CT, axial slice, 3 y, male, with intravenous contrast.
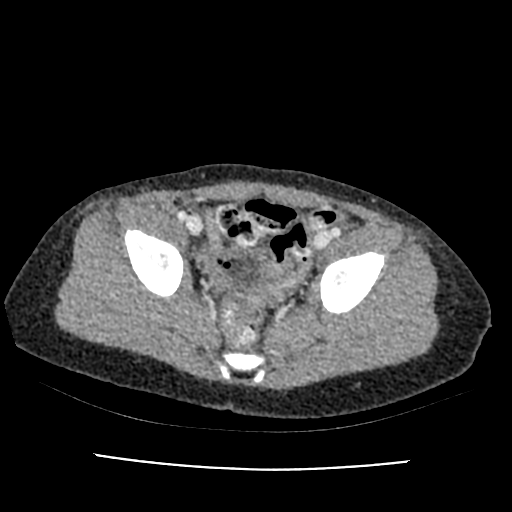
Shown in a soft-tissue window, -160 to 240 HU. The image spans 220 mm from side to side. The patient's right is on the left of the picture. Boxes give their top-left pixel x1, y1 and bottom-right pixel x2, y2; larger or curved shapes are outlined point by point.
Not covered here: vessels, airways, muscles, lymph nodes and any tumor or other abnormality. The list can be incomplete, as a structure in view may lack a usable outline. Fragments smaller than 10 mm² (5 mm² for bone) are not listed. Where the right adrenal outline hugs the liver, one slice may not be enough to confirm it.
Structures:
| Label | Position |
|---|---|
| Small intestine | outline [202, 206, 212, 208, 218, 231, 237, 249, 252, 249, 264, 237, 286, 231, 305, 216, 314, 234, 311, 245, 316, 256, 305, 279, 289, 299, 270, 308, 264, 298, 254, 292, 229, 288, 215, 297, 212, 295, 209, 284, 194, 267, 191, 257, 193, 244, 205, 235, 200, 212] with a hole [236, 255, 246, 255, 257, 262, 260, 277, 253, 284, 242, 286, 223, 275, 223, 261]; 11.4 cm² |
| Large intestine | outline [256, 197, 265, 197, 272, 202, 292, 206, 299, 215, 285, 229, 265, 234, 252, 247, 233, 245, 218, 227, 215, 215, 216, 208, 223, 203, 239, 203]; x1=309 y1=206 x2=346 y2=229; 6.5 cm² |
| Rectum | x1=219 y1=291 x2=264 y2=348; 3.8 cm² |
| Urinary bladder | x1=223 y1=257 x2=258 y2=284; 1.5 cm² |
| Bones | outline [135, 229, 172, 245, 178, 251, 183, 263, 182, 276, 179, 285, 171, 295, 161, 296, 149, 290, 134, 271, 125, 244, 125, 235, 128, 230]; x1=220 y1=366 x2=229 y2=377; x1=225 y1=353 x2=262 y2=369; x1=254 y1=370 x2=263 y2=381; outline [367, 252, 375, 252, 384, 257, 384, 263, 369, 291, 357, 304, 345, 312, 336, 313, 326, 309, 320, 296, 320, 282, 326, 268, 335, 261] |
| Skin surface | outline [224, 163, 297, 170, 330, 178, 375, 194, 426, 224, 464, 262, 487, 299, 489, 322, 468, 367, 443, 385, 379, 409, 318, 420, 273, 420, 207, 409, 106, 383, 46, 362, 20, 345, 6, 313, 6, 295, 35, 246, 59, 217, 91, 194, 117, 184] |